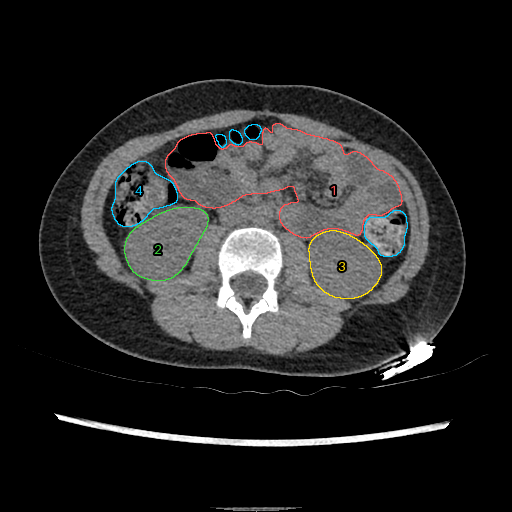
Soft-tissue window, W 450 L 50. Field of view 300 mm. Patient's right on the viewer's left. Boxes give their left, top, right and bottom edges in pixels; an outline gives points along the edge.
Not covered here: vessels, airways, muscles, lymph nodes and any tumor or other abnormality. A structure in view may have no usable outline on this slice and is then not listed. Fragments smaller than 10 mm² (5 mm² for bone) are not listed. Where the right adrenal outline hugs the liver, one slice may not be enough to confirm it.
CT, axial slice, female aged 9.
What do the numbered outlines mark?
1: small intestine
2: right kidney
3: left kidney
4: large intestine
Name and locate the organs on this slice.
The small intestine is at outline (275, 123) (333, 140) (341, 145) (345, 154) (360, 152) (378, 169) (393, 177) (399, 187) (401, 204) (382, 215) (369, 214) (358, 235) (328, 228) (306, 238) (290, 232) (279, 219) (280, 208) (298, 200) (292, 186) (267, 193) (246, 194) (227, 205) (212, 208) (184, 198) (166, 171) (167, 155) (180, 139) (188, 135) (210, 132) (222, 149) (229, 144) (242, 146) (249, 141) (261, 144) (263, 129) (265, 127) (271, 132); 54.8 cm². Large intestine at outline (137, 161) (148, 162) (157, 174) (170, 180) (176, 189) (177, 200) (170, 205) (154, 208) (142, 221) (135, 225) (122, 226) (114, 219) (111, 210) (115, 198) (115, 181) (127, 167); left=215, top=134, right=226, bottom=147; left=229, top=129, right=242, bottom=145; left=244, top=124, right=261, bottom=139; outline (393, 210) (400, 210) (406, 216) (407, 228) (404, 236) (404, 245) (400, 252) (396, 255) (383, 256) (380, 255) (377, 249) (365, 238) (364, 224) (369, 217) (384, 217); 17.0 cm². Right kidney: outline (177, 207) (199, 208) (208, 217) (207, 226) (186, 264) (177, 274) (165, 280) (151, 280) (137, 275) (125, 257) (126, 238) (141, 223); 15.1 cm². Left kidney at outline (329, 230) (349, 234) (366, 245) (378, 258) (381, 264) (381, 275) (367, 293) (354, 298) (334, 297) (324, 292) (314, 281) (309, 261) (309, 244) (316, 235); 13.3 cm². The bones are at outline (244, 228) (258, 228) (269, 232) (277, 239) (281, 253) (281, 266) (273, 279) (277, 310) (268, 310) (259, 314) (251, 325) (249, 337) (243, 336) (244, 327) (238, 316) (227, 307) (220, 307) (217, 304) (220, 288) (223, 285) (219, 254) (230, 234) with a hole (249, 268) (261, 273) (268, 280) (268, 287) (262, 298) (248, 314) (245, 314) (233, 295) (228, 279) (235, 273). The skin surface is at outline (214, 79) (296, 84) (333, 90) (381, 112) (418, 144) (453, 202) (465, 250) (461, 292) (434, 341) (415, 343) (399, 357) (393, 357) (374, 369) (340, 377) (279, 375) (249, 369) (202, 369) (157, 363) (124, 353) (91, 335) (64, 311) (44, 276) (38, 244) (44, 208) (57, 180) (85, 145) (132, 105) (182, 84).